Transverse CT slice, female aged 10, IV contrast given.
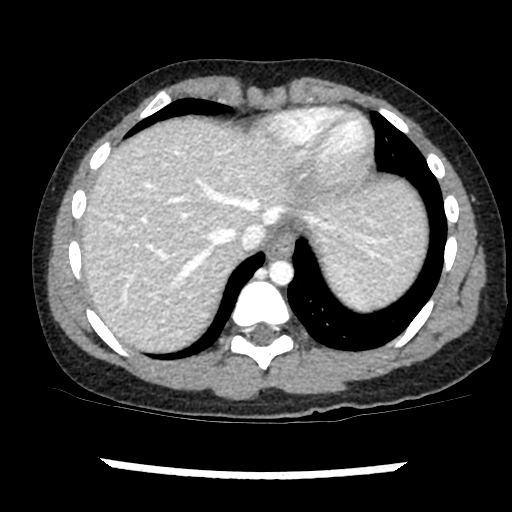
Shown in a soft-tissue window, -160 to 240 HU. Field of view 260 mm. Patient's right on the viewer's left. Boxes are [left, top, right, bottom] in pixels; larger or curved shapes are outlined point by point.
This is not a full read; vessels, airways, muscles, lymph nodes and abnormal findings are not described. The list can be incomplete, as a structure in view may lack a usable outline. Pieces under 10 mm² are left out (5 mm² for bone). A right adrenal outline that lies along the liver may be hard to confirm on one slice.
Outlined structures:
[{"structure": "liver", "location": ["outline 185,118 213,120 246,134 255,150 288,173 294,196 291,203 272,205 262,213 257,223 244,227 240,238 242,251 225,271 209,318 199,333 177,349 151,351 119,336 105,322 94,303 85,271 86,216 96,178 125,143 145,130", "outline 378,176 397,177 411,188 421,206 427,234 424,253 414,276 386,305 381,304 373,283 365,274 346,265 320,259 305,212 310,194 330,198 341,196"], "area": "about 109.9 cm² on this slice"},
{"structure": "right lung", "location": ["outline 185,98 193,98 195,100 206,100 208,102 214,102 216,104 220,104 226,107 226,109 224,111 220,111 217,113 194,113 189,111 182,115 172,115 164,119 158,119 134,131 134,128 143,120 159,112 169,104 177,100 183,100", "outline 260,253 262,254 263,262 241,286 229,316 214,340 206,347 194,353 181,356 177,355 195,344 208,331 220,309 228,281 233,272 243,262"], "area": "about 6.7 cm² on this slice"},
{"structure": "heart", "location": ["outline 318,104 343,104 360,110 368,118 373,133 374,156 368,176 358,185 331,196 322,195 300,182 279,162 257,149 250,138 252,124 259,118 285,108"], "area": "about 21.8 cm² on this slice"},
{"structure": "spinal canal", "location": ["[251, 325, 274, 344]"]},
{"structure": "esophagus", "location": ["[266, 232, 293, 259]"], "area": "about 1.7 cm² on this slice"},
{"structure": "left lung", "location": ["outline 373,112 410,141 437,182 447,228 443,261 431,294 400,332 376,347 340,349 315,339 290,305 288,287 296,273 293,258 296,243 303,240 307,245 331,296 347,311 358,316 385,310 405,296 422,272 430,248 430,218 422,194 405,175 378,166"], "area": "about 26.8 cm² on this slice"},
{"structure": "spleen", "location": ["outline 324,263 342,266 364,276 371,283 376,293 379,305 368,311 360,311 348,305 337,295 327,281 322,269 322,264"], "area": "about 4.3 cm² on this slice"},
{"structure": "skeleton", "location": ["[68, 241, 81, 278]", "[71, 190, 86, 218]", "outline 87,310 91,310 103,322 127,355 118,353 102,339 89,322 87,318", "[90, 143, 110, 169]", "[140, 92, 170, 117]", "outline 283,335 288,336 291,339 293,343 291,349 275,355 264,369 261,368 252,357 244,353 235,352 231,348 231,342 235,336 242,337 254,346 262,347 268,346 274,340", "[233, 281, 288, 326]", "[380, 109, 407, 132]", "outline 430,301 433,304 426,320 405,343 400,346 397,346 396,342 403,336 411,322 423,307", "[427, 154, 444, 177]", "[444, 195, 458, 222]", "[444, 237, 457, 270]"]},
{"structure": "outer skin contour", "location": ["outline 213,58 263,61 322,58 367,66 414,91 456,128 489,184 501,219 508,257 508,301 493,348 477,369 447,389 420,399 288,419 163,415 93,394 64,372 42,331 32,281 34,229 52,173 75,133 116,93 164,66"]}]